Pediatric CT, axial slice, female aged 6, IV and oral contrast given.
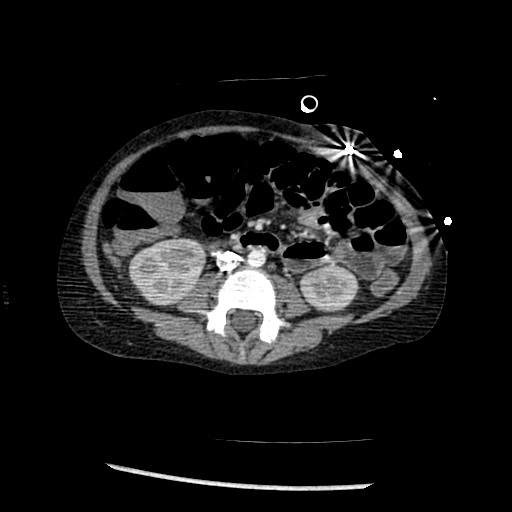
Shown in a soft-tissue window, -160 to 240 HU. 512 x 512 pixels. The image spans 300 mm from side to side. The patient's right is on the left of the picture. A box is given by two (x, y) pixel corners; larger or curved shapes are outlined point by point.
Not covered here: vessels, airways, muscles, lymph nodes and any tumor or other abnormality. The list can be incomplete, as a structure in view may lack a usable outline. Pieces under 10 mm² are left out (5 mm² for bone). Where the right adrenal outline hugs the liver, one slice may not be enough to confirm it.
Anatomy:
| Label | Position |
|---|---|
| Large intestine | outline (224, 132) (256, 140) (259, 148) (208, 204) (203, 206) (191, 197) (187, 198) (185, 212) (176, 222) (181, 226) (180, 233) (142, 243) (132, 253) (121, 257) (121, 269) (114, 266) (102, 249) (101, 241) (110, 241) (113, 234) (104, 228) (101, 210) (104, 202) (116, 192) (125, 170) (145, 153) (172, 140); (370, 268)-(399, 299); 39.0 cm² |
| Right kidney | outline (178, 238) (192, 240) (202, 248) (204, 262) (199, 277) (191, 291) (178, 301) (168, 304) (153, 303) (133, 283) (129, 271) (130, 263) (139, 252) (157, 243); 13.0 cm² |
| Small intestine | outline (265, 140) (284, 140) (300, 150) (309, 149) (316, 156) (328, 158) (336, 168) (344, 169) (356, 180) (368, 181) (380, 199) (394, 205) (407, 231) (407, 241) (399, 259) (384, 264) (377, 275) (368, 279) (338, 261) (294, 272) (281, 261) (282, 250) (287, 244) (319, 241) (331, 250) (346, 232) (303, 225) (295, 220) (294, 211) (282, 202) (271, 212) (247, 221) (232, 233) (204, 236) (199, 228) (201, 216) (215, 207) (218, 198) (262, 149); 51.4 cm² |
| Duodenum | (208, 230)-(282, 254); 4.0 cm² |
| Left kidney | (300, 265)-(357, 311); 7.0 cm² |
| Bones | outline (244, 270) (259, 272) (271, 284) (275, 301) (273, 309) (276, 317) (282, 323) (278, 327) (275, 337) (269, 342) (260, 338) (263, 314) (256, 309) (241, 307) (228, 309) (225, 314) (226, 322) (223, 327) (223, 334) (207, 328) (209, 321) (207, 313) (211, 312) (218, 304) (219, 292) (226, 280) (231, 275) |
| Skin surface | outline (201, 110) (242, 110) (334, 124) (365, 136) (417, 191) (439, 227) (447, 256) (447, 282) (443, 304) (433, 326) (412, 341) (382, 347) (336, 365) (265, 375) (230, 375) (177, 362) (120, 357) (97, 349) (79, 337) (60, 307) (56, 272) (66, 227) (80, 195) (94, 175) (127, 142) (153, 126) |